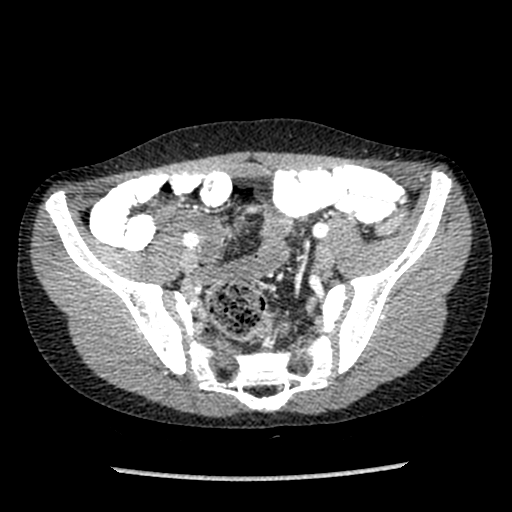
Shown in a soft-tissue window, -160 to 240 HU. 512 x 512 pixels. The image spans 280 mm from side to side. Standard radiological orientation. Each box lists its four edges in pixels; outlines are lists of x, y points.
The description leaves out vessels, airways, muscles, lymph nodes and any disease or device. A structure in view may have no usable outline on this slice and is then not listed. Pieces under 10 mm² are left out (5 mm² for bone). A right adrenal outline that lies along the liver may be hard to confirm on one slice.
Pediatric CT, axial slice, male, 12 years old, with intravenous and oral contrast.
Structures:
Small intestine at outline (244, 163) (271, 171) (313, 171) (356, 164) (397, 182) (407, 199) (375, 223) (361, 221) (328, 206) (293, 224) (284, 240) (287, 255) (273, 271) (256, 277) (222, 278) (208, 283) (197, 278) (199, 237) (189, 228) (158, 229) (141, 249) (110, 245) (98, 239) (90, 229) (93, 205) (124, 181) (155, 173) (192, 174); 63.9 cm². Large intestine: outline (228, 280) (247, 284) (265, 297) (271, 323) (267, 331) (261, 336) (248, 341) (236, 340) (219, 330) (211, 321) (205, 306) (206, 293) (214, 283); outline (401, 207) (406, 208) (408, 210) (408, 214) (403, 222) (393, 232) (384, 236) (377, 235) (374, 232) (374, 227) (395, 210); 11.0 cm². Bones at outline (60, 191) (63, 192) (78, 233) (88, 249) (103, 264) (107, 264) (107, 267) (122, 277) (135, 282) (157, 284) (161, 288) (163, 306) (180, 328) (186, 367) (183, 373) (175, 373) (160, 359) (144, 335) (137, 330) (138, 326) (132, 322) (134, 319) (121, 298) (82, 270) (69, 256) (45, 208) (49, 198); outline (174, 292) (180, 293) (185, 298) (185, 302) (190, 309) (189, 310) (191, 314) (192, 327) (194, 330) (193, 334) (190, 337) (186, 331) (184, 322) (179, 317) (179, 314) (175, 309) (177, 301) (174, 297); outline (323, 335) (330, 341) (332, 349) (331, 372) (325, 378) (327, 384) (316, 389) (294, 392) (277, 409) (252, 408) (235, 396) (201, 388) (188, 352) (193, 341) (211, 351) (207, 364) (219, 384) (238, 375) (240, 365) (237, 356) (259, 353) (288, 353) (286, 370) (290, 374) (304, 377) (310, 372) (314, 361) (308, 349) with a hole (256, 383) (283, 383) (284, 389) (274, 396) (260, 399) (242, 391) (244, 385); left=322, top=284, right=346, bottom=332; outline (434, 171) (443, 173) (451, 183) (432, 240) (390, 288) (381, 317) (368, 342) (357, 359) (339, 373) (338, 334) (354, 295) (350, 282) (355, 277) (378, 273) (403, 252) (424, 211). Skin surface: outline (264, 118) (308, 120) (377, 142) (434, 152) (450, 159) (461, 169) (481, 206) (492, 250) (487, 307) (467, 354) (434, 388) (391, 409) (340, 423) (273, 430) (207, 429) (158, 423) (109, 409) (72, 389) (38, 351) (28, 330) (18, 293) (19, 229) (33, 193) (58, 172) (100, 162) (172, 130) (209, 122).